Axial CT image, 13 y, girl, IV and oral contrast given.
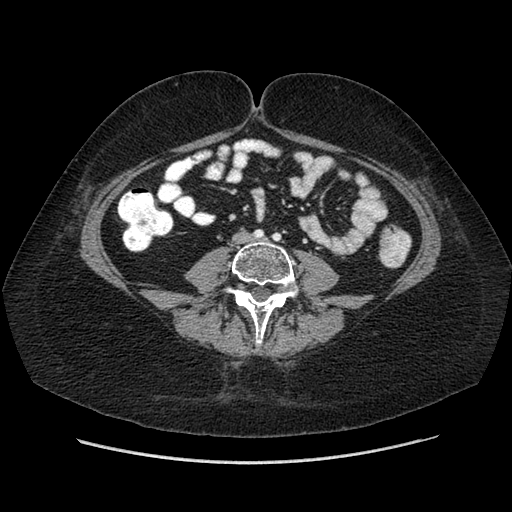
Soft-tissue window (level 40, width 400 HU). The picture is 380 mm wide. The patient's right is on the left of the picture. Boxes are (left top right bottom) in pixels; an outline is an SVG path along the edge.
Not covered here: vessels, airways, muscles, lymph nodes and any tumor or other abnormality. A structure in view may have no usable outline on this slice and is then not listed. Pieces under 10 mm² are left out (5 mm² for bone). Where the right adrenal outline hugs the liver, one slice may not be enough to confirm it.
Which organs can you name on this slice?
Small intestine and large intestine.
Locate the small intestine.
Outline M207 148L213 151L212 154L193 165L178 180L179 187L191 197L193 207L197 212H210L216 216V218L208 225H197L190 218L183 216L172 203H163L158 197L157 191L164 181V174L167 168L171 164L199 150Z; outline M221 145L229 146V155L225 161L223 175L219 180L205 179L203 177V174L207 167L213 163L216 157L217 148Z; outline M244 138H255L264 140L275 146L280 151V154L278 157H271L262 153L250 151L247 155L245 164L240 170L241 178L237 182L229 183L226 179L233 165L232 145L237 140Z; (251 187 265 222); outline M297 151L309 152L314 157L329 155L350 172L363 170L379 189L388 207V214L376 224L356 252L343 255L318 244L302 230L298 218L312 214L327 234L341 236L353 225L350 217L354 211V203L359 197V186L346 180L337 169L331 168L315 181L304 199L296 198L292 193L290 178L302 176V166L293 156Z.
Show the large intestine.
At (117 186 173 251); (379 224 411 268).
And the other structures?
Bones: outline M229 290H241L243 292L249 293L257 302H263L274 294H281L286 292L294 293L292 295L287 296L280 307L276 306L271 311L265 325V329L261 338V343L259 344L254 339L256 331L254 319L251 313L245 306L239 305L236 302L235 294Z; (232 241 294 284)
Skin surface: outline M200 70L232 74L255 94L289 74L313 72L340 76L379 92L422 129L472 194L511 261L510 292L499 332L481 375L471 387L430 407L362 429L299 437L238 439L143 427L103 415L37 385L18 349L2 296V285L22 241L66 167L114 109L155 82Z